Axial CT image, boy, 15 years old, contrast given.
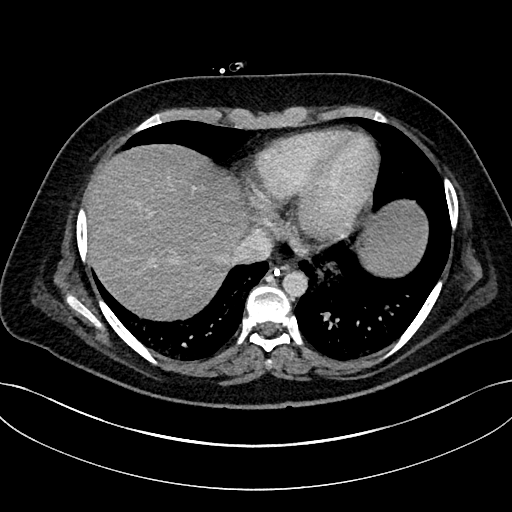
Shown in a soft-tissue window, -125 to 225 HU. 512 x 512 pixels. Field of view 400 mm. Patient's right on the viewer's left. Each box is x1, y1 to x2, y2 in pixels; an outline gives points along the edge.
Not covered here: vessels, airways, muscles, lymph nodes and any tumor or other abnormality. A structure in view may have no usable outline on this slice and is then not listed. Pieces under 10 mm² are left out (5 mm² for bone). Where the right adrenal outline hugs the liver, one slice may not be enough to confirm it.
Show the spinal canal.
At x1=261 y1=321 x2=276 y2=336.
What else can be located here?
Right lung: outline [101, 288, 119, 305, 131, 313, 134, 316, 134, 318, 122, 322, 104, 299, 101, 293]; outline [181, 120, 200, 122, 222, 128, 234, 128, 242, 130, 247, 136, 236, 149, 227, 155, 218, 157, 175, 142, 139, 143, 127, 146, 128, 141, 143, 130]; outline [263, 262, 267, 265, 267, 270, 254, 285, 245, 287, 239, 292, 243, 309, 237, 327, 212, 353, 204, 354, 198, 350, 189, 353, 187, 350, 189, 345, 186, 341, 176, 343, 166, 339, 161, 333, 158, 337, 153, 336, 153, 333, 147, 333, 150, 322, 154, 324, 176, 322, 181, 327, 187, 328, 191, 320, 202, 311, 211, 310, 210, 303, 232, 269, 237, 266, 251, 266]; 40.5 cm²
Left lung: outline [359, 118, 392, 126, 431, 163, 443, 185, 449, 216, 449, 250, 437, 280, 401, 333, 397, 336, 392, 334, 371, 347, 363, 347, 358, 342, 350, 351, 344, 348, 341, 352, 328, 354, 315, 347, 302, 332, 296, 318, 296, 307, 305, 294, 322, 292, 346, 278, 335, 256, 336, 251, 344, 249, 368, 276, 391, 282, 409, 276, 417, 268, 430, 239, 428, 214, 415, 198, 394, 197, 375, 206, 382, 143, 357, 121] with a hole [385, 303, 392, 306, 392, 316, 381, 311] with a hole [324, 309, 329, 309, 333, 317, 340, 317, 337, 329, 328, 330, 327, 324, 321, 322, 319, 313]; 80.5 cm²
Heart: outline [325, 127, 354, 128, 366, 132, 377, 146, 378, 167, 373, 192, 354, 227, 337, 241, 312, 245, 260, 209, 244, 190, 242, 176, 252, 159, 270, 142, 296, 132]; 72.8 cm²
Esophagus: x1=270 y1=266 x2=285 y2=279; 1.1 cm²
Liver: outline [152, 144, 183, 146, 228, 170, 239, 185, 247, 212, 247, 230, 225, 277, 210, 300, 199, 311, 183, 319, 146, 319, 125, 307, 99, 278, 89, 253, 87, 205, 96, 180, 113, 157, 138, 146]; outline [402, 199, 416, 203, 425, 216, 427, 222, 425, 247, 414, 267, 404, 275, 380, 276, 371, 272, 361, 262, 356, 240, 377, 211, 391, 202]; 161.9 cm²
Bones: outline [70, 296, 83, 306, 100, 324, 97, 325, 94, 321, 92, 321, 80, 311, 76, 311, 68, 301, 68, 298]; x1=76 y1=211 x2=87 y2=259; outline [100, 302, 107, 306, 121, 324, 146, 349, 155, 362, 152, 362, 145, 358, 121, 338, 106, 319, 100, 307]; x1=138 y1=115 x2=160 y2=129; outline [260, 287, 275, 288, 282, 292, 285, 296, 289, 305, 289, 309, 285, 316, 287, 318, 294, 317, 301, 341, 300, 343, 297, 343, 291, 335, 290, 332, 292, 329, 290, 327, 289, 328, 281, 321, 273, 321, 270, 319, 260, 322, 257, 321, 249, 329, 247, 328, 245, 336, 241, 342, 238, 342, 243, 330, 243, 321, 250, 316, 247, 309, 248, 299, 251, 293]; outline [255, 333, 265, 340, 278, 338, 285, 333, 289, 337, 289, 342, 279, 343, 269, 351, 266, 351, 261, 345, 250, 341, 250, 337]; x1=374 y1=112 x2=385 y2=121; outline [438, 283, 441, 284, 439, 293, 423, 321, 405, 343, 389, 354, 417, 316, 429, 295]; x1=445 y1=180 x2=457 y2=227
Skin surface: outline [235, 66, 252, 74, 338, 72, 372, 76, 408, 88, 442, 110, 472, 145, 511, 217, 511, 333, 473, 347, 384, 389, 352, 399, 308, 407, 222, 409, 175, 403, 132, 391, 15, 337, 1, 325, 1, 270, 50, 166, 75, 130, 100, 108, 128, 92, 164, 80, 209, 76]